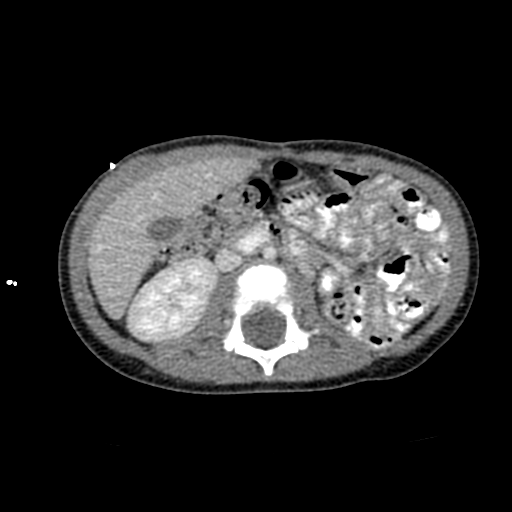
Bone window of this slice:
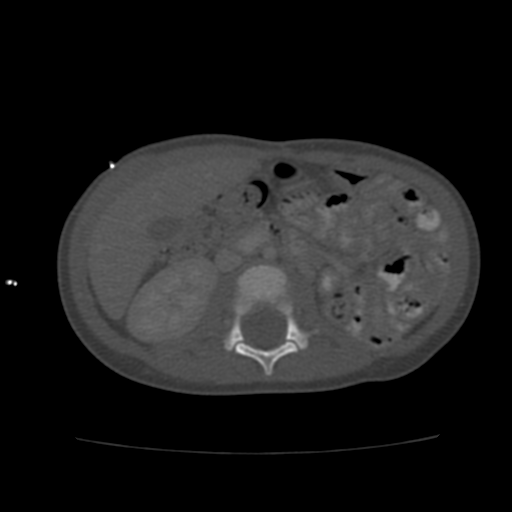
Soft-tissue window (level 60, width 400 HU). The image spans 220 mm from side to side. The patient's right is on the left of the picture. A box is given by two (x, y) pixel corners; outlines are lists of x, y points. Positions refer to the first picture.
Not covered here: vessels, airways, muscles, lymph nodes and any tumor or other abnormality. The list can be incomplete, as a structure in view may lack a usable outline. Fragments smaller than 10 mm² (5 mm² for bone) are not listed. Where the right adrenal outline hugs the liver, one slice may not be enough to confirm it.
Axial CT image, girl aged 4, with intravenous and oral contrast.
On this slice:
[{"structure": "liver", "location": ["outline (226, 156) (251, 157) (258, 160) (258, 164) (248, 175) (190, 213) (163, 213) (147, 223) (145, 233) (158, 245) (157, 254) (141, 276) (122, 315) (117, 319) (111, 318) (96, 295) (88, 268) (88, 241) (101, 211) (125, 188) (160, 168) (194, 159)"]},
{"structure": "gallbladder", "location": ["(147, 215)-(185, 244)"]},
{"structure": "duodenum", "location": ["outline (262, 219) (275, 220) (287, 226) (291, 251) (295, 256) (315, 268) (316, 273) (312, 278) (304, 278) (298, 269) (280, 252) (280, 247) (277, 244) (266, 244) (247, 256) (238, 254) (232, 248) (232, 239) (239, 232) (250, 224)"]},
{"structure": "small intestine", "location": ["outline (381, 174) (390, 174) (411, 184) (435, 207) (449, 237) (450, 263) (445, 290) (435, 307) (396, 341) (370, 347) (352, 338) (345, 330) (353, 314) (352, 291) (344, 283) (322, 293) (316, 289) (319, 274) (326, 267) (347, 258) (281, 217) (277, 206) (281, 197) (294, 188) (349, 193)"]},
{"structure": "large intestine", "location": ["outline (284, 158) (301, 164) (304, 168) (303, 175) (281, 187) (263, 212) (238, 226) (205, 256) (187, 257) (163, 265) (158, 263) (160, 250) (176, 240) (188, 227) (186, 219) (189, 215) (268, 164)", "(320, 284)-(351, 326)", "(327, 167)-(371, 190)"]},
{"structure": "right kidney", "location": ["outline (204, 258) (215, 267) (217, 280) (198, 324) (189, 332) (166, 341) (144, 341) (134, 336) (126, 325) (126, 317) (133, 300) (145, 284) (172, 265)"]},
{"structure": "skeleton", "location": ["outline (260, 264) (279, 268) (284, 273) (285, 293) (291, 302) (291, 315) (298, 328) (309, 335) (307, 346) (280, 357) (273, 364) (269, 375) (255, 359) (236, 353) (233, 349) (229, 351) (224, 347) (224, 340) (236, 316) (234, 305) (238, 297) (238, 278) (248, 268) with a hole (259, 300) (272, 303) (287, 319) (285, 341) (276, 348) (266, 351) (246, 344) (240, 329) (240, 317)"]},
{"structure": "outer skin contour", "location": ["outline (208, 134) (268, 141) (337, 139) (362, 142) (411, 157) (440, 174) (463, 200) (478, 243) (475, 293) (465, 318) (453, 335) (428, 359) (402, 375) (318, 391) (223, 395) (187, 393) (136, 381) (102, 362) (77, 335) (62, 302) (58, 251) (66, 221) (87, 188) (119, 159) (157, 142)"]}]